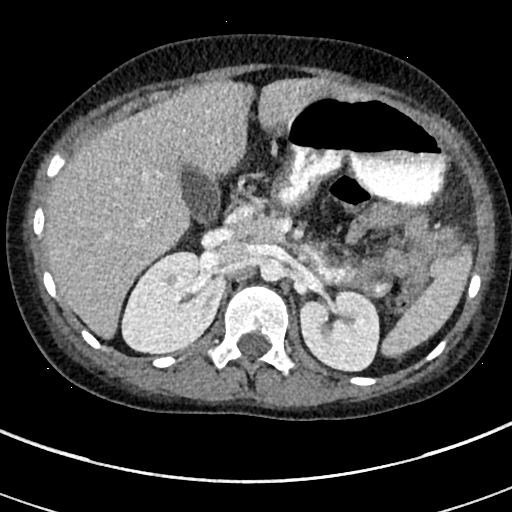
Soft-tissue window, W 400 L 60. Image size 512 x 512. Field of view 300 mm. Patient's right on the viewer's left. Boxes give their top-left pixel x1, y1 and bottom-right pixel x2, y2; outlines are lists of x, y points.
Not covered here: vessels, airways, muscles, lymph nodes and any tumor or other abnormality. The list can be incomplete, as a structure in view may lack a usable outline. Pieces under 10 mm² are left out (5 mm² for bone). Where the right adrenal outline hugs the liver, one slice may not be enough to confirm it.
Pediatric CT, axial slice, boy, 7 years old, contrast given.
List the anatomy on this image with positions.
- Liver: outline [219, 81, 246, 83, 254, 89, 247, 109, 245, 155, 233, 170, 220, 178, 195, 161, 179, 158, 175, 162, 177, 194, 189, 223, 172, 246, 135, 277, 121, 305, 113, 336, 104, 340, 74, 312, 51, 273, 45, 250, 45, 222, 52, 187, 76, 153, 110, 126, 184, 91]; outline [294, 77, 328, 78, 349, 84, 363, 91, 330, 92, 311, 97, 291, 114, 278, 132, 271, 133, 264, 128, 259, 118, 261, 89, 268, 83]
- Right kidney: outline [178, 251, 193, 252, 198, 261, 197, 273, 182, 298, 184, 301, 190, 300, 211, 278, 225, 277, 217, 312, 201, 335, 179, 349, 161, 353, 131, 349, 120, 333, 128, 297, 153, 263]
- Gallbladder: x1=177 y1=161 x2=220 y2=226
- Duodenum: outline [255, 196, 263, 196, 267, 201, 267, 208, 264, 211, 246, 219, 239, 226, 239, 238, 237, 240, 208, 249, 202, 246, 200, 242, 201, 237, 208, 229, 218, 225, 239, 203]
- Vertebral canal: x1=238 y1=332 x2=270 y2=357
- Pancreas: x1=241 y1=216 x2=288 y2=246
- Stomach: outline [346, 94, 368, 94, 394, 104, 421, 121, 443, 143, 449, 155, 450, 168, 440, 194, 431, 204, 412, 207, 384, 199, 366, 187, 344, 161, 338, 171, 320, 184, 301, 211, 291, 213, 274, 205, 270, 189, 286, 152, 290, 120, 314, 98]
- Small bowel: outline [376, 200, 426, 209, 433, 226, 448, 222, 459, 226, 463, 232, 458, 247, 451, 254, 430, 261, 427, 267, 429, 279, 417, 295, 409, 288, 399, 287, 397, 279, 390, 290, 377, 299, 361, 291, 328, 286, 294, 253, 295, 245, 309, 235, 334, 236, 345, 241, 350, 221]
- Left kidney: outline [340, 291, 362, 294, 370, 300, 378, 314, 380, 335, 377, 352, 367, 367, 357, 371, 344, 371, 327, 365, 310, 351, 302, 337, 301, 306, 308, 300, 322, 303, 332, 322, 338, 316, 335, 294]
- Large bowel: x1=324 y1=172 x2=373 y2=214; x1=382 y1=290 x2=415 y2=317; x1=386 y1=232 x2=403 y2=249
- Spleen: outline [464, 244, 472, 248, 471, 270, 450, 316, 432, 336, 418, 346, 395, 357, 383, 357, 380, 347, 385, 335, 433, 280, 430, 265, 436, 260, 452, 256]
- Bone: x1=34 y1=209 x2=44 y2=234; x1=43 y1=272 x2=55 y2=296; x1=47 y1=155 x2=64 y2=176; x1=82 y1=330 x2=100 y2=348; x1=153 y1=357 x2=174 y2=367; outline [256, 286, 275, 293, 285, 306, 287, 325, 283, 335, 283, 350, 293, 364, 287, 373, 261, 359, 271, 349, 272, 343, 259, 329, 242, 333, 236, 342, 240, 355, 229, 359, 220, 368, 209, 353, 224, 340, 225, 316, 231, 300, 238, 292]; x1=351 y1=377 x2=375 y2=385; x1=427 y1=342 x2=444 y2=359; x1=468 y1=275 x2=479 y2=297
- Body surface (skin): outline [242, 33, 335, 38, 392, 54, 438, 84, 461, 109, 487, 149, 510, 196, 510, 294, 481, 357, 459, 380, 437, 395, 394, 411, 357, 419, 293, 421, 252, 415, 145, 411, 108, 401, 75, 385, 47, 360, 30, 335, 12, 291, 6, 261, 5, 230, 14, 181, 35, 141, 78, 96, 134, 56, 179, 40]